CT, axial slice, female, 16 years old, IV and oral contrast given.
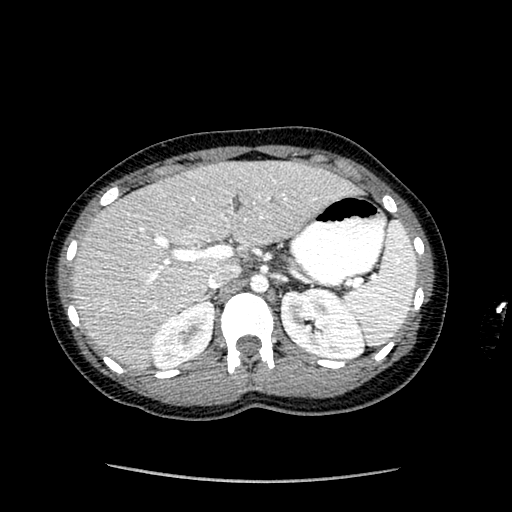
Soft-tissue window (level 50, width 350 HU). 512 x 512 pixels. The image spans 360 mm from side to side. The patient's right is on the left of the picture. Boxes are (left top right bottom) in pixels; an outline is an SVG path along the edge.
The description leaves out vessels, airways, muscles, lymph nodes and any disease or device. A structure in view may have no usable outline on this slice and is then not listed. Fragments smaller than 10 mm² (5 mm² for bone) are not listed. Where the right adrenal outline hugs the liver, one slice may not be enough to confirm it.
On this slice:
| Label | Position |
|---|---|
| Liver | outline M244 161H283L312 166L338 175L364 192L334 197L284 239L263 244L246 243L235 252L218 255L217 265L205 278L208 294L166 318L151 334L150 366L135 369L116 360L99 347L87 331L73 295L76 256L90 225L105 208L146 186L205 166Z |
| Right kidney | outline M203 301L210 302L214 307L213 326L206 347L192 359L173 368H157L153 363L151 349L156 330L171 317Z |
| Spinal canal | (236 336 260 354) |
| Left kidney | outline M314 288L335 295L354 317L364 341L363 351L358 356L351 359H336L315 355L300 347L286 332L281 318L283 296L290 291L300 293Z |
| Stomach | outline M345 196H359L374 203L386 217V230L379 257L371 270L352 275L336 286H326L308 277L298 267L289 246L293 237L326 205Z |
| Spleen | outline M391 220L400 222L408 236L415 259L416 281L409 309L399 329L387 341L369 346L360 322L343 296L376 277Z |
| Bones | (66 241 77 260); (68 305 79 326); (100 187 118 205); (104 356 123 373); (155 369 179 378); outline M246 292L260 297L270 310L273 322L271 337L274 341L271 349L274 366L269 368L267 363L262 360L259 353L261 340L255 335L246 334L236 341V349L240 353L238 356L240 364L230 373L227 368V345L220 319L226 304L238 294Z; (318 359 344 368); (374 342 393 360); (382 195 396 212); (413 237 424 254); (413 288 423 309); (496 303 503 312) |
| Skin surface | outline M276 126L320 128L348 138L383 164L430 213L445 249L449 289L441 330L429 356L416 374L388 397L361 409L329 415H295L253 408L219 419L186 421L154 415L107 397L81 374L65 354L48 314L46 261L52 239L65 213L96 179L148 146L198 132Z; (482 301 504 347) |